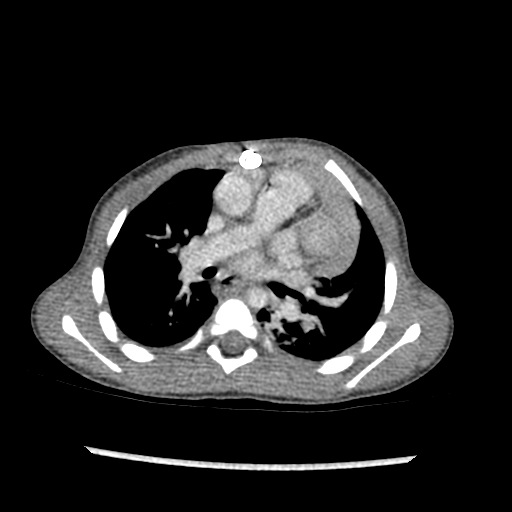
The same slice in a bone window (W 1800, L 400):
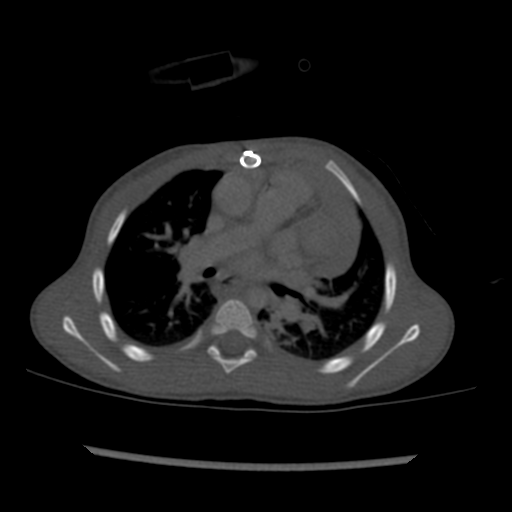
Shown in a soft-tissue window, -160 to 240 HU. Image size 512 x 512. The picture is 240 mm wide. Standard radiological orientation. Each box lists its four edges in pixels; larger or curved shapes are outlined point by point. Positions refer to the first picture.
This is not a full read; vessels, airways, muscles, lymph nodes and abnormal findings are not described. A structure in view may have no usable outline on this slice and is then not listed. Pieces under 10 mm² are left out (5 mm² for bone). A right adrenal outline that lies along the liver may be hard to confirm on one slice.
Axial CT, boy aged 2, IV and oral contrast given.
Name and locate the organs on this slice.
| Structure | Location |
|---|---|
| Right lung | outline (187, 170) (218, 170) (222, 174) (211, 190) (211, 206) (204, 229) (192, 234) (184, 227) (182, 239) (164, 249) (179, 265) (176, 274) (179, 287) (167, 315) (171, 318) (174, 305) (180, 302) (187, 308) (190, 306) (194, 284) (205, 283) (215, 302) (190, 335) (172, 343) (150, 345) (131, 337) (116, 321) (106, 291) (104, 266) (129, 215) (160, 187) with a hole (166, 222) (172, 227) (172, 240) (161, 241) (160, 248) (156, 250) (153, 241) (144, 234) (161, 233) |
| Esophagus | left=214, top=272, right=242, bottom=293 |
| Spinal canal | left=220, top=330, right=244, bottom=353 |
| Left lung | outline (363, 219) (369, 223) (383, 257) (383, 292) (379, 307) (371, 324) (358, 338) (328, 357) (314, 358) (311, 348) (306, 354) (303, 353) (297, 344) (300, 337) (287, 328) (294, 324) (304, 336) (314, 330) (323, 338) (328, 336) (324, 322) (313, 306) (316, 306) (318, 311) (323, 308) (340, 310) (355, 290) (358, 284) (354, 281) (347, 289) (336, 293) (332, 281) (345, 274) (355, 261) (362, 237) |
| Bones | outline (65, 315) (71, 318) (82, 337) (98, 353) (114, 363) (120, 369) (119, 371) (113, 370) (83, 342) (64, 331) (62, 327) (62, 320); left=91, top=268, right=103, bottom=302; left=99, top=312, right=116, bottom=341; left=107, top=210, right=125, bottom=243; left=122, top=344, right=152, bottom=362; left=184, top=330, right=201, bottom=348; outline (212, 345) (214, 345) (219, 350) (220, 355) (224, 359) (238, 359) (244, 354) (246, 350) (249, 349) (254, 350) (256, 356) (251, 361) (238, 366) (229, 373) (227, 373) (222, 366) (213, 359) (212, 356) (207, 352) (207, 349); left=211, top=299, right=256, bottom=338; left=234, top=146, right=262, bottom=168; left=319, top=356, right=351, bottom=374; outline (330, 160) (332, 160) (349, 179) (357, 192) (360, 201) (357, 201) (344, 185) (330, 171) (326, 169) (325, 165); outline (415, 323) (418, 324) (420, 331) (418, 336) (413, 341) (409, 341) (397, 347) (366, 372) (357, 381) (355, 385) (352, 387) (347, 386) (348, 382) (394, 346) (404, 335) (406, 330); left=362, top=322, right=385, bottom=351; left=385, top=264, right=397, bottom=311 |
| Skin surface | outline (277, 137) (309, 138) (340, 149) (365, 167) (393, 200) (403, 221) (415, 270) (440, 296) (451, 314) (449, 344) (430, 370) (393, 392) (336, 404) (282, 405) (257, 401) (165, 399) (120, 391) (90, 381) (68, 368) (43, 346) (32, 325) (34, 304) (40, 294) (73, 263) (82, 247) (96, 204) (117, 180) (147, 160) (174, 148) |